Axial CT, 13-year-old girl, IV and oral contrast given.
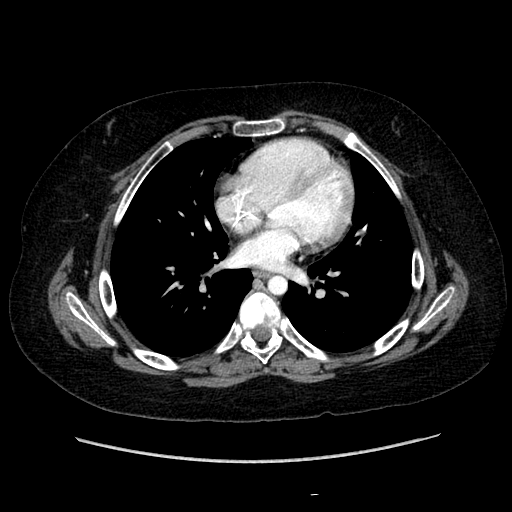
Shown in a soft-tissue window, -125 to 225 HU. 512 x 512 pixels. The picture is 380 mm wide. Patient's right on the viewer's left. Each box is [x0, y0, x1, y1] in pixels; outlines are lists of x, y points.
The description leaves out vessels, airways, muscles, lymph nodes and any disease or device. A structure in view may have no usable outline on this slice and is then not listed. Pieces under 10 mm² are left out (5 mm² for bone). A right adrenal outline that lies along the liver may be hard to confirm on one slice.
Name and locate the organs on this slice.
Right breast at outline 214,87 221,88 226,95 222,113 183,123 120,168 103,172 83,157 79,147 80,133 112,108 167,92. Right lung at outline 202,138 247,138 250,141 215,179 213,209 227,237 227,252 223,258 215,251 212,253 215,261 199,272 197,290 205,294 208,291 206,280 223,270 248,270 252,277 251,287 243,296 229,328 218,341 190,355 168,355 143,343 122,317 110,271 112,248 132,199 154,167 179,146 with a hole 204,214 212,226 211,232 203,224 with a hole 166,265 176,268 174,276 164,268 with a hole 178,278 184,287 163,296 166,288. The heart is at outline 284,135 315,136 339,147 349,161 354,186 353,213 347,233 330,251 297,272 240,263 232,255 228,235 214,206 216,181 225,166 252,146. Spinal canal: [253, 324, 270, 341]. Esophagus: [253, 269, 271, 279]. The left lung is at outline 353,152 378,172 405,218 411,240 411,291 399,316 376,339 351,351 329,351 309,341 292,324 282,307 282,300 290,282 305,288 309,295 312,293 320,300 326,295 323,287 326,280 317,275 310,276 308,269 333,251 355,226 352,215 356,189 350,163 with a hole 365,223 368,224 368,233 362,244 356,246 353,234 with a hole 330,268 341,273 329,278 325,273 with a hole 335,287 349,295 344,298 334,291. The left breast is at outline 323,83 365,88 410,109 446,146 448,162 445,168 434,174 412,172 350,125 309,111 303,104 304,91. The skeleton is at outline 69,292 77,298 89,317 114,342 113,344 108,343 94,328 73,313 70,307 70,303 67,299 67,294; [99, 272, 115, 316]; outline 164,142 167,142 171,146 171,149 167,155 165,155 159,161 156,162 148,170 143,181 137,186 123,214 119,220 116,221 115,220 118,207 122,202 122,198 129,188 132,180 150,156; outline 136,350 143,350 147,352 149,351 161,354 167,357 176,367 174,369 160,369 154,367 140,359 135,353; outline 234,324 238,325 241,329 241,333 237,337 237,341 231,347 218,351 217,349 227,337; [232, 117, 283, 136]; [240, 292, 279, 328]; outline 272,329 274,329 277,334 281,337 281,341 278,347 267,358 266,362 264,363 256,355 244,348 242,345 242,340 248,333 255,343 254,346 260,350 263,350 269,346 268,342 272,336; outline 283,319 287,319 292,327 306,341 323,354 325,359 319,359 307,355 287,338 280,327 281,321; outline 350,133 352,133 379,159 383,167 389,172 392,177 398,193 396,193 393,190 383,175 367,157 358,150 348,146 345,143 344,140; outline 406,320 407,325 400,337 385,351 376,354 375,343 394,327; [412, 252, 423, 287]; outline 450,284 455,289 452,300 436,311 428,321 417,329 415,329 414,326 421,321 424,314 431,308 433,302 441,291. Outer skin contour: outline 284,82 348,84 393,98 422,118 456,157 477,191 495,232 507,289 499,332 483,368 455,389 417,403 360,413 277,421 148,419 100,409 64,391 25,356 14,336 8,309 10,286 23,248 22,213 42,173 76,134 105,112 122,104 176,90.